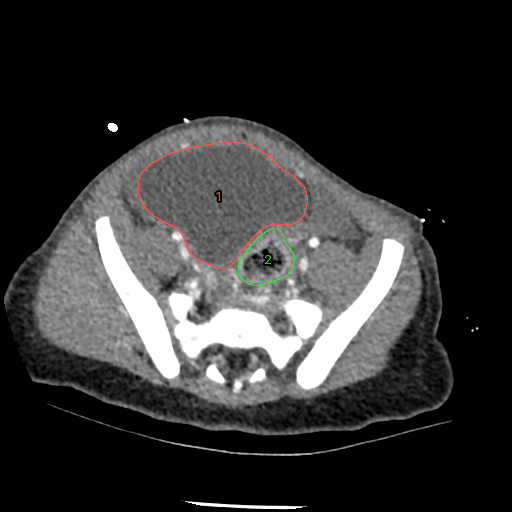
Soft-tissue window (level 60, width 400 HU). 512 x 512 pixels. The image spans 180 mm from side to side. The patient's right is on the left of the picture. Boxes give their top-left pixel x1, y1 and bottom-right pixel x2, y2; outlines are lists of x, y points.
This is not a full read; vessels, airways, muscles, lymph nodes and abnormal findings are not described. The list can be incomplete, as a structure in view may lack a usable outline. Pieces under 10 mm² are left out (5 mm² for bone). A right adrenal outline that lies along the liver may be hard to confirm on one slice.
Transverse CT slice, female under 2 years old, IV contrast given.
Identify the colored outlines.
1: urinary bladder
2: large intestine
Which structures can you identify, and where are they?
Urinary bladder: outline [222, 142, 245, 143, 259, 149, 293, 175, 304, 186, 307, 195, 305, 212, 299, 221, 264, 227, 227, 268, 215, 267, 195, 258, 181, 233, 153, 216, 138, 194, 140, 174, 152, 162, 177, 150]; about 17.3 cm² on this slice
Uterus and cervix: x1=205 y1=270 x2=217 y2=288
Large intestine: x1=238 y1=228 x2=294 y2=285; about 2.8 cm² on this slice
Skeleton: outline [104, 216, 109, 219, 115, 241, 132, 273, 155, 299, 161, 310, 173, 352, 179, 363, 179, 371, 172, 378, 165, 377, 157, 368, 105, 270, 96, 234, 96, 221]; outline [196, 290, 199, 293, 193, 296, 191, 308, 185, 316, 195, 325, 209, 322, 221, 310, 231, 308, 263, 315, 271, 329, 281, 338, 296, 336, 296, 326, 283, 305, 289, 300, 295, 305, 300, 302, 311, 304, 321, 315, 321, 319, 314, 332, 302, 339, 300, 347, 281, 368, 273, 363, 269, 353, 261, 346, 239, 347, 213, 342, 203, 347, 196, 356, 190, 357, 182, 349, 174, 333, 179, 320, 172, 313, 168, 299, 172, 293, 189, 295]; x1=206 y1=364 x2=224 y2=383; x1=249 y1=368 x2=264 y2=382; outline [386, 239, 393, 239, 403, 246, 401, 261, 391, 286, 346, 345, 324, 379, 315, 387, 308, 389, 302, 387, 297, 381, 299, 366, 332, 321, 366, 288, 378, 267]
Outer skin contour: outline [209, 115, 236, 116, 278, 130, 350, 183, 395, 204, 417, 220, 437, 264, 441, 288, 441, 334, 452, 370, 451, 387, 439, 405, 415, 417, 351, 431, 264, 437, 153, 419, 47, 383, 29, 369, 1, 305, 2, 291, 15, 270, 49, 233, 82, 189, 116, 158, 161, 129]